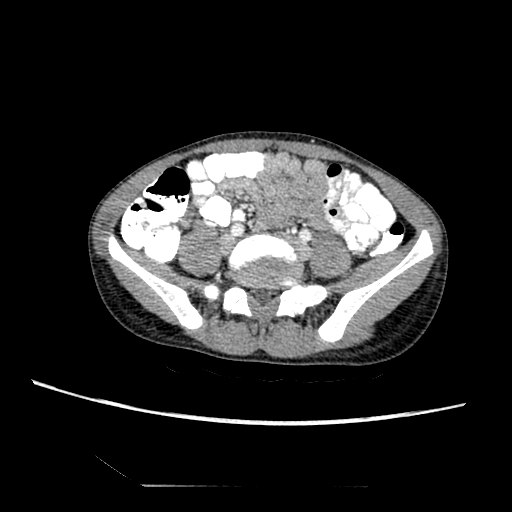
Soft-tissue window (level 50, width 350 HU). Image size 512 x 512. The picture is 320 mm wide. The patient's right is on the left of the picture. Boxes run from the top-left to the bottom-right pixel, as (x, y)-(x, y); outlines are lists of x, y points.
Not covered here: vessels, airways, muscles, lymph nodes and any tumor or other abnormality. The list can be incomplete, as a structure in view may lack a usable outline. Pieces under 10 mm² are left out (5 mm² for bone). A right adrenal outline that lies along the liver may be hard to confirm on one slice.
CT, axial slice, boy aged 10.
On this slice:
| Structure | Location |
|---|---|
| Small intestine | outline (268, 150) (286, 151) (303, 160) (322, 159) (344, 164) (371, 182) (388, 199) (395, 210) (395, 218) (370, 249) (353, 254) (334, 233) (314, 229) (305, 223) (290, 223) (279, 230) (252, 230) (255, 214) (250, 194) (240, 187) (233, 186) (222, 193) (244, 212) (245, 221) (224, 227) (192, 213) (193, 181) (186, 167) (189, 161) (212, 153); 52.7 cm² |
| Large intestine | outline (173, 164) (178, 164) (187, 171) (191, 188) (187, 208) (179, 219) (180, 237) (177, 252) (170, 261) (161, 262) (143, 250) (134, 249) (126, 244) (120, 231) (120, 220) (134, 198) (151, 184) (166, 166); outline (397, 220) (402, 220) (406, 225) (406, 231) (402, 242) (388, 253) (369, 257) (367, 255) (368, 252) (378, 244) (382, 239) (382, 234) (386, 232); 20.8 cm² |
| Bones | outline (111, 236) (125, 253) (138, 265) (156, 277) (181, 288) (186, 293) (190, 304) (202, 319) (201, 324) (197, 328) (191, 329) (182, 325) (169, 306) (148, 284) (127, 266) (112, 257) (108, 248) (109, 238); (204, 285)-(217, 298); (224, 287)-(251, 315); outline (261, 235) (273, 236) (287, 244) (295, 255) (295, 259) (290, 260) (286, 259) (283, 256) (277, 257) (271, 254) (267, 254) (246, 261) (238, 268) (234, 267) (230, 263) (230, 256) (234, 248) (240, 242) (247, 238); (277, 285)-(326, 316); outline (423, 230) (429, 235) (432, 253) (405, 269) (373, 293) (350, 318) (339, 339) (332, 342) (323, 339) (318, 330) (332, 315) (340, 300) (348, 292) (374, 282) (398, 265) (411, 251) |
| Skin surface | outline (248, 130) (294, 132) (333, 142) (396, 177) (436, 212) (448, 243) (445, 284) (429, 325) (403, 353) (388, 361) (355, 367) (233, 361) (154, 343) (126, 329) (110, 313) (96, 287) (88, 251) (90, 220) (100, 201) (125, 177) (156, 158) (210, 136) |